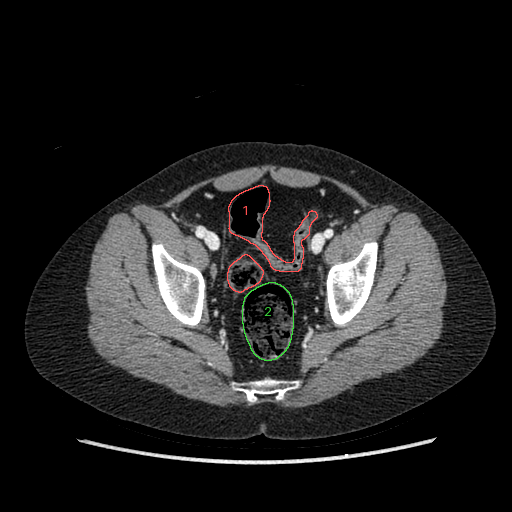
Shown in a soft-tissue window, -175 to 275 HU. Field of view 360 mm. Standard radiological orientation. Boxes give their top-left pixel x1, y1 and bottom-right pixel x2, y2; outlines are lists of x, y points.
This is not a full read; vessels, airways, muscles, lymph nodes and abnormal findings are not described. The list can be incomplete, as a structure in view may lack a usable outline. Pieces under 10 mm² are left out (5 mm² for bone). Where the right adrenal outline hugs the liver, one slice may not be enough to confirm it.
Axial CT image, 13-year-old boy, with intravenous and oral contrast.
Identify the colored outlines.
1: large intestine
2: rectum
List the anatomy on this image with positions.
- Large intestine: x1=227 y1=254 x2=263 y2=292; outline [258, 185, 267, 187, 270, 200, 262, 218, 262, 239, 276, 256, 286, 262, 291, 262, 294, 258, 294, 231, 309, 211, 315, 211, 317, 214, 309, 227, 309, 234, 301, 241, 303, 258, 301, 268, 298, 271, 273, 269, 266, 257, 254, 244, 229, 231, 228, 206, 231, 200, 239, 193]
- Rectum: outline [268, 282, 280, 284, 289, 292, 293, 304, 293, 328, 286, 350, 275, 359, 264, 360, 253, 353, 246, 339, 242, 323, 242, 305, 244, 297, 251, 290]
- Bones: outline [160, 243, 176, 261, 196, 268, 204, 280, 202, 312, 199, 321, 195, 325, 185, 324, 180, 321, 166, 307, 162, 298, 152, 253, 152, 246]; outline [263, 380, 299, 380, 301, 381, 301, 383, 300, 386, 295, 389, 287, 389, 280, 397, 280, 399, 276, 398, 278, 392, 275, 391, 272, 393, 254, 393, 253, 395, 256, 399, 253, 401, 250, 401, 248, 399, 244, 391, 234, 387, 234, 383, 242, 383, 248, 381, 259, 382]; outline [371, 242, 377, 244, 377, 252, 373, 281, 367, 299, 349, 321, 344, 324, 337, 324, 332, 319, 327, 302, 326, 282, 329, 271, 339, 263, 355, 259, 364, 244]
- Skin surface: outline [248, 141, 310, 144, 341, 152, 409, 190, 460, 234, 487, 278, 495, 306, 495, 328, 487, 351, 465, 378, 430, 401, 355, 433, 309, 441, 271, 437, 217, 441, 175, 435, 122, 421, 68, 395, 37, 371, 26, 348, 26, 311, 36, 282, 67, 238, 104, 206, 177, 160, 213, 146]